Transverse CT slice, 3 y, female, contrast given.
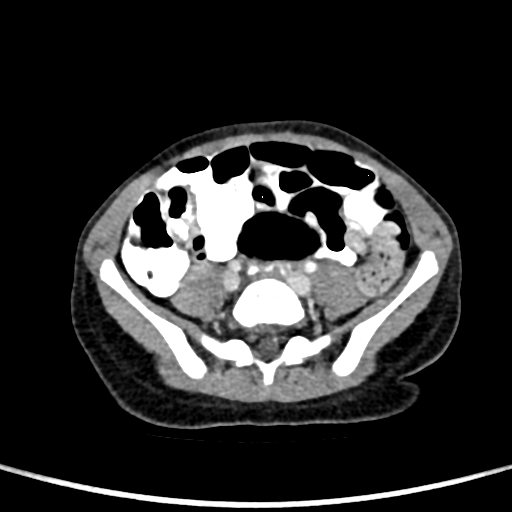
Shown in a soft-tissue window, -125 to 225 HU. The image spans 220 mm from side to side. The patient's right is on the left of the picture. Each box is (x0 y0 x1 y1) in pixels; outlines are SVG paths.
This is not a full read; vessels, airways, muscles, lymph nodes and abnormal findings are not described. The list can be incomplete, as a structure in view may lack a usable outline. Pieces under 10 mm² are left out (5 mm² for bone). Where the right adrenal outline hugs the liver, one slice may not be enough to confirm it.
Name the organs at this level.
Large intestine and small intestine.
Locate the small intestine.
Outline M272 140L348 153L376 170L393 194L401 209L387 211L373 225L361 255L351 267L324 258L314 260L317 269L310 273L243 274L234 258L220 262L207 259L202 232L181 243L170 229L162 196L150 187L166 170L191 156Z with a hole M264 209H278L310 223L320 235V247L309 259L300 262L247 260L236 249L235 237L250 214Z.
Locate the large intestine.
Outline M149 189L159 195L166 225L179 244L188 242L197 234L204 237V259L190 264L175 290L164 297L154 295L136 283L127 273L121 259L122 240L131 212L140 196Z; outline M262 211L282 212L307 223L318 235V247L298 261H257L247 258L237 247L238 235L248 218Z; outline M391 211H400L404 214L411 232V247L396 283L384 295L372 298L358 280L356 266L364 254L372 230Z.
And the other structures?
Bones: outline M106 261H110L114 265L126 286L147 309L176 326L183 333L187 343L203 363L204 372L202 375L198 377L189 375L182 368L158 329L143 313L102 278L100 271L102 265Z; outline M205 338H210L221 343L232 340H239L244 343L249 349L252 361L248 364L241 365L230 359L220 357L206 347L203 342Z; (234 279 302 325); outline M294 337H301L310 341H314L319 338L325 337L327 338V343L317 352L306 356L296 363L281 362L276 367L272 379L268 382L266 381L264 379L260 365L263 363H270L277 360L282 354L286 345Z; outline M427 252L432 254L435 259L437 265L436 271L389 312L371 336L354 368L345 375L337 373L334 369V364L348 344L353 330L359 324L389 306L396 299L412 277L422 256Z
Skin surface: outline M280 120L319 122L358 138L404 170L443 207L455 227L461 252V309L453 337L421 376L408 406L379 421L291 427L233 426L197 431L166 429L145 423L127 413L110 396L74 330L70 294L74 258L82 231L98 207L124 180L183 138L228 124Z